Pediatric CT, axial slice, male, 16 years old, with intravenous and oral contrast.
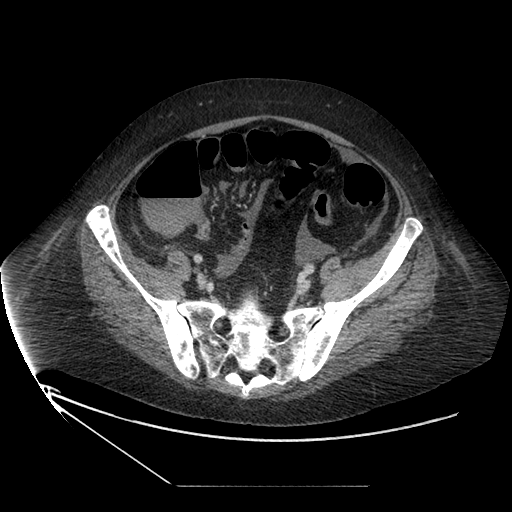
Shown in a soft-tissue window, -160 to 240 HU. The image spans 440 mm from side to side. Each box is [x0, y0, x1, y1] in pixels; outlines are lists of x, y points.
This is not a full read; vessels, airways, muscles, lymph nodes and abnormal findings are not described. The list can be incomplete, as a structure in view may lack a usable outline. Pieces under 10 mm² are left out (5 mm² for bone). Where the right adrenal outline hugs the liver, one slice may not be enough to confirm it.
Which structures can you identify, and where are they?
| Label | Position |
|---|---|
| Small intestine | [194, 209, 210, 240]; outline 257,127 270,128 277,134 274,141 275,160 271,164 263,167 250,157 245,170 234,171 221,156 213,169 207,172 202,170 199,153 199,144 202,137 220,137 227,132 243,133; outline 244,216 247,218 250,226 249,239 245,248 242,251 239,253 232,253 230,249 240,239 241,236 240,221 |
| Large intestine | outline 189,137 197,139 196,155 203,192 202,201 191,222 176,235 165,238 153,232 144,222 133,183 164,147; outline 289,129 311,130 319,133 333,148 333,152 331,159 319,171 313,183 296,198 282,204 274,196 274,185 278,174 288,163 278,155 277,140 282,132; [310, 188, 332, 225]; [341, 161, 387, 209] |
| Skeleton | outline 96,206 108,208 121,259 140,285 159,299 173,297 178,303 215,301 224,313 214,324 228,341 234,337 230,315 248,302 268,322 268,338 278,343 284,341 290,336 284,320 288,311 321,307 329,301 350,298 378,272 409,218 421,224 421,231 395,273 349,313 328,358 314,375 304,381 294,378 283,384 273,382 252,388 244,396 238,385 226,380 228,374 236,373 247,385 258,375 274,376 276,365 264,357 254,369 244,369 236,356 230,354 219,374 211,377 195,340 192,344 199,373 195,379 184,375 174,363 155,310 112,261 89,226 86,217 |
| Outer skin contour | outline 230,78 283,78 335,88 377,111 409,141 462,223 495,261 509,286 497,339 482,364 420,395 337,423 286,431 181,417 61,373 36,375 29,368 2,301 1,261 50,213 99,154 139,115 177,92 |